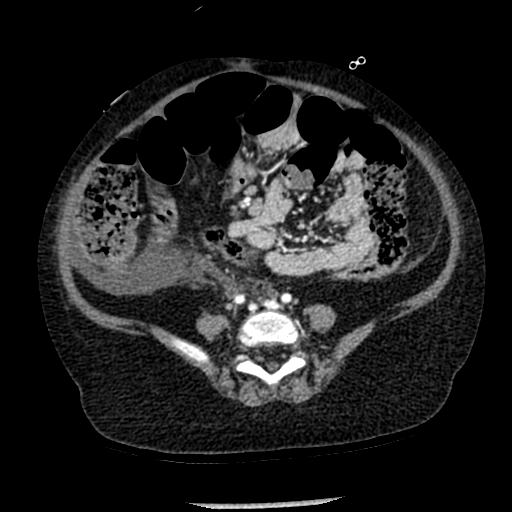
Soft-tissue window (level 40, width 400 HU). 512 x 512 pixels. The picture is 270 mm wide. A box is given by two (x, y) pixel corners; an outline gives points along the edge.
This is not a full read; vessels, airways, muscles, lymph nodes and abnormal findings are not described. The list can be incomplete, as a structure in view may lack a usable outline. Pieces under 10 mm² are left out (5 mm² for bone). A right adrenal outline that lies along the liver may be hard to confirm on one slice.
CT, axial slice, male, 2 years old, contrast-enhanced.
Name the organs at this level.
Large intestine and small intestine.
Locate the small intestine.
Outline (228, 70) (260, 74) (271, 83) (289, 88) (300, 98) (325, 94) (344, 110) (349, 121) (346, 140) (362, 159) (358, 169) (362, 186) (357, 201) (366, 213) (364, 226) (374, 242) (360, 261) (338, 270) (319, 269) (298, 276) (284, 276) (266, 267) (263, 257) (268, 248) (250, 245) (243, 235) (228, 236) (230, 222) (248, 220) (261, 213) (266, 190) (289, 156) (285, 152) (262, 157) (260, 146) (244, 134) (238, 118) (203, 100) (194, 89) (200, 79) with a hole (338, 173) (342, 176) (344, 189) (327, 207) (324, 217) (334, 223) (351, 222) (344, 239) (337, 245) (309, 252) (279, 253) (274, 247) (275, 240) (295, 203) (288, 196) (288, 191) (318, 191); (227, 153)-(257, 193); about 49.9 cm² on this slice.
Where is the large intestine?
Outline (187, 91) (194, 92) (212, 108) (235, 119) (241, 131) (237, 154) (221, 165) (211, 163) (205, 153) (187, 157) (181, 181) (169, 186) (177, 206) (178, 230) (168, 249) (145, 250) (130, 261) (114, 263) (87, 259) (74, 232) (72, 212) (98, 157) (121, 136) (137, 138) (150, 115); outline (213, 224) (219, 224) (223, 226) (226, 230) (226, 235) (228, 238) (238, 240) (249, 248) (260, 251) (260, 260) (257, 269) (250, 269) (234, 265) (228, 262) (213, 246) (202, 245) (198, 238) (198, 231) (205, 226); outline (350, 107) (364, 110) (392, 130) (407, 157) (407, 198) (403, 208) (410, 231) (409, 250) (394, 271) (366, 282) (330, 277) (362, 262) (375, 245) (375, 238) (366, 225) (367, 211) (359, 200) (364, 186) (360, 171) (364, 158) (349, 140) (351, 121) (347, 110); about 67.9 cm² on this slice.
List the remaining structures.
- Skeleton: (176, 341)-(206, 359); outline (292, 357) (301, 358) (304, 361) (304, 364) (283, 375) (272, 383) (269, 383) (255, 374) (241, 371) (237, 368) (241, 363) (249, 361) (259, 366) (268, 374) (272, 375) (278, 371); (242, 312)-(296, 344)
- Outer skin contour: outline (204, 58) (305, 60) (348, 70) (406, 111) (441, 147) (461, 175) (475, 205) (482, 232) (485, 255) (483, 307) (473, 345) (447, 399) (438, 412) (423, 424) (392, 435) (332, 447) (235, 455) (172, 455) (111, 441) (88, 420) (76, 387) (52, 343) (40, 301) (37, 252) (46, 205) (73, 151) (118, 96) (170, 66)